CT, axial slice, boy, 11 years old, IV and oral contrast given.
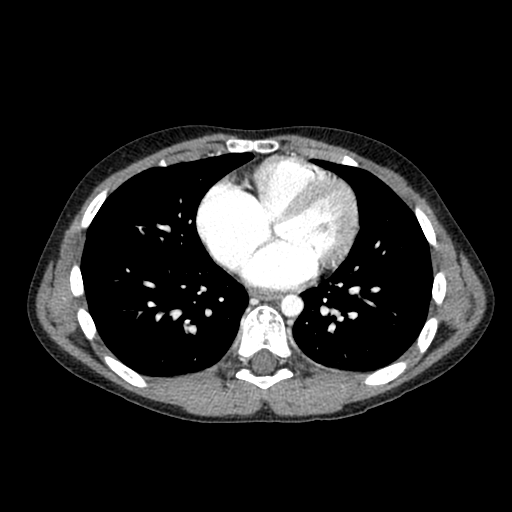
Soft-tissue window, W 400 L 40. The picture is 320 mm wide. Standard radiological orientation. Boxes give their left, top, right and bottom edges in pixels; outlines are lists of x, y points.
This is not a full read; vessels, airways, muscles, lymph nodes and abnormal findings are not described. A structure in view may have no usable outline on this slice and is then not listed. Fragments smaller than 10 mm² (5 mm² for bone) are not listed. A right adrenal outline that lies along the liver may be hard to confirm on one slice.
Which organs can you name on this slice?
Spinal canal, right lung, left lung, heart and esophagus.
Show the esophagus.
At left=247, top=288, right=280, bottom=301.
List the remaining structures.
- Spinal canal: left=252, top=352, right=274, bottom=374
- Right lung: outline (226, 154) (249, 154) (251, 158) (228, 171) (207, 189) (197, 204) (194, 219) (190, 217) (187, 223) (194, 223) (197, 237) (213, 263) (247, 295) (235, 335) (225, 352) (205, 367) (157, 375) (134, 369) (106, 344) (90, 312) (82, 276) (82, 256) (88, 229) (108, 198) (138, 174) (152, 168) (167, 168) with a hole (156, 222) (168, 223) (172, 232) (168, 234) (159, 230) (154, 226) with a hole (137, 224) (147, 227) (144, 236) (134, 227) with a hole (142, 279) (149, 279) (157, 288) (152, 290) (143, 286) with a hole (201, 283) (208, 290) (198, 296) (195, 292) with a hole (148, 299) (158, 305) (147, 308) (135, 321) (137, 313) (131, 310) (143, 309) with a hole (174, 307) (184, 311) (177, 321) (172, 322) (167, 315) (158, 323) (153, 320) (158, 309) with a hole (206, 307) (212, 309) (210, 318) (203, 314) with a hole (186, 317) (198, 326) (195, 336) (188, 337) (181, 328)
- Left lung: outline (327, 162) (364, 170) (381, 181) (410, 210) (429, 250) (431, 292) (423, 324) (399, 355) (373, 368) (351, 367) (338, 361) (334, 364) (317, 361) (301, 348) (294, 337) (294, 324) (306, 306) (302, 294) (323, 282) (332, 285) (333, 274) (349, 255) (360, 231) (356, 192) (343, 177) (322, 164) with a hole (351, 285) (360, 285) (361, 294) (378, 307) (373, 308) (349, 296) (347, 289) with a hole (373, 285) (378, 285) (381, 291) (370, 294) (368, 292) with a hole (324, 295) (329, 305) (343, 313) (353, 309) (358, 317) (353, 321) (346, 318) (338, 323) (333, 334) (328, 333) (325, 328) (330, 320) (318, 311)
- Heart: outline (266, 154) (291, 156) (318, 166) (345, 181) (355, 196) (357, 227) (344, 259) (335, 269) (323, 269) (315, 284) (301, 291) (250, 286) (242, 282) (211, 256) (196, 226) (198, 209) (208, 191) (252, 159)
- Bones: left=70, top=266, right=82, bottom=295; left=78, top=309, right=95, bottom=338; outline (104, 191) (105, 197) (102, 203) (89, 223) (86, 226) (83, 226) (81, 224) (82, 219) (88, 206) (99, 194); outline (107, 356) (118, 361) (135, 372) (143, 380) (145, 385) (140, 387) (133, 385) (125, 380) (108, 365) (105, 360); left=227, top=140, right=278, bottom=154; outline (283, 369) (286, 369) (291, 372) (292, 375) (288, 378) (281, 379) (264, 389) (254, 383) (244, 379) (240, 379) (236, 376) (236, 374) (242, 370) (247, 370) (250, 374) (256, 377) (273, 376); left=239, top=306, right=289, bottom=356; left=342, top=156, right=356, bottom=165; outline (400, 362) (404, 363) (405, 367) (393, 379) (385, 383) (375, 385) (367, 384) (365, 382) (370, 375) (378, 370); outline (416, 209) (419, 209) (429, 220) (434, 231) (435, 244) (431, 243) (427, 239) (416, 215); outline (432, 318) (436, 320) (435, 333) (428, 346) (423, 351) (421, 351) (418, 345) (418, 339) (425, 324); left=432, top=273, right=446, bottom=303
- Skin surface: outline (194, 124) (248, 130) (286, 126) (337, 128) (377, 140) (406, 158) (433, 186) (489, 278) (494, 297) (493, 312) (478, 341) (447, 371) (391, 401) (349, 417) (298, 423) (204, 423) (179, 419) (132, 403) (85, 381) (64, 367) (40, 342) (27, 312) (30, 283) (60, 213) (87, 173) (118, 148) (152, 132)